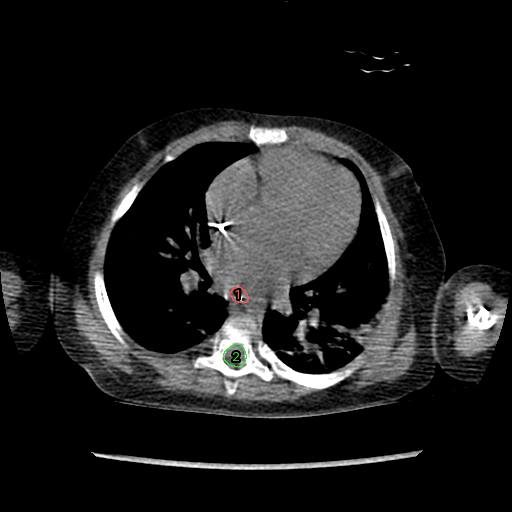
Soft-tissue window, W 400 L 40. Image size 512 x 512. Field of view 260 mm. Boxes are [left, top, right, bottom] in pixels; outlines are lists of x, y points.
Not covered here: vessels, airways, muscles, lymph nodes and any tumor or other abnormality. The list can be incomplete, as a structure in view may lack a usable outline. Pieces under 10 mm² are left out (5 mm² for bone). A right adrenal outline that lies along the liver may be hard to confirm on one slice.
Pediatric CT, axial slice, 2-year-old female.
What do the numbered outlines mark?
1: esophagus
2: spinal canal
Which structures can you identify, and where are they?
Spinal canal: [223, 344, 246, 366]
Right lung: outline 206,142 238,142 249,146 246,155 224,167 205,189 203,200 209,244 201,245 197,222 196,247 183,254 186,260 202,266 209,281 206,291 224,300 226,315 212,333 198,328 204,336 199,342 179,351 156,351 139,343 116,316 104,279 106,251 116,225 151,178 164,165 with a hole 166,236 171,237 180,248 177,250 172,247 166,241 with a hole 188,267 205,279 190,297 183,293 179,284 179,275
Left lung: outline 345,163 352,165 361,175 371,196 387,260 388,291 374,318 352,332 361,350 350,361 331,371 305,373 293,369 278,357 263,340 262,326 270,310 289,314 292,311 290,290 324,272 353,239 359,224 361,191 356,175 with a hole 312,310 318,313 318,323 309,326 299,336 297,325
Heart: outline 278,145 307,148 352,172 360,193 357,229 340,255 325,270 304,283 270,291 227,286 218,279 213,266 205,209 208,186 233,162
Esophagus: [230, 287, 248, 302]
Right nipple region: [134, 128, 150, 148]
Left nipple region: [388, 157, 411, 178]
Bones: outline 97,276 99,276 103,282 107,299 119,326 119,328 116,329 116,331 121,340 112,333 100,311 95,291 95,279; outline 134,187 136,187 137,189 135,191 135,195 130,205 121,215 114,219 113,218 115,213 123,199; outline 228,324 238,330 245,332 243,334 247,337 248,343 254,356 271,372 270,379 266,380 252,371 234,376 227,375 218,369 203,365 199,362 197,366 195,365 198,359 209,358 212,356 214,352 220,348 221,342 229,338 225,330 225,327 with a hole 233,342 242,343 245,349 246,365 238,371 230,369 221,358 227,348; [226, 382, 235, 393]; [250, 129, 285, 143]; outline 265,345 283,364 295,372 308,375 336,374 338,376 342,376 342,378 322,388 314,388 302,385 282,376 275,371 273,365 260,353 259,348; outline 378,206 387,222 393,242 393,273 389,265 389,260 381,229 381,223 377,211; [467, 306, 497, 329]
Skin surface: outline 209,107 334,120 373,136 393,150 406,163 419,186 449,263 455,267 488,265 510,274 510,300 481,373 468,381 440,375 397,401 373,407 305,417 238,417 125,403 101,390 54,337 47,335 32,345 21,345 14,336 1,301 1,252 42,263 53,262 87,189 131,136 172,114